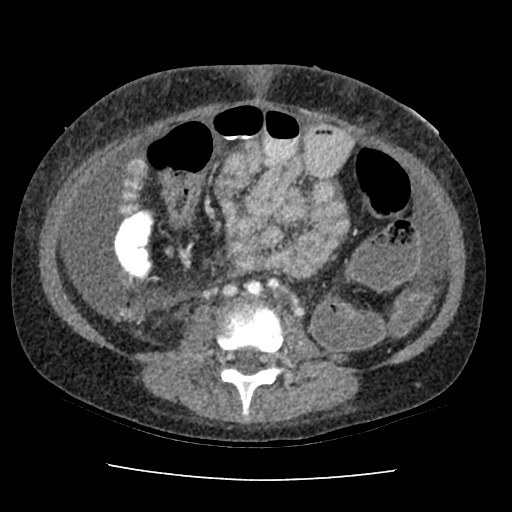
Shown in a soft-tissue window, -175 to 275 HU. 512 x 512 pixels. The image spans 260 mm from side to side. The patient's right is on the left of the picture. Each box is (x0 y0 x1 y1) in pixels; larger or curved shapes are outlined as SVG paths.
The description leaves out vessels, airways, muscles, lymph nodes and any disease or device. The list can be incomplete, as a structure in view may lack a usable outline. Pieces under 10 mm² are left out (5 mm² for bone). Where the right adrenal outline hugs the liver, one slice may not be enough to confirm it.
Axial CT image, 4-year-old male, with intravenous contrast.
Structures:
- Small intestine: outline M138 156L145 161L147 166V176L140 194L141 202L153 214V225L150 230L151 269L149 275L143 279L129 275L117 260L113 250L114 237L123 217L117 210V206L124 173L130 160Z; outline M240 103L272 106L301 118L338 126L355 139L353 150L339 173L352 221L351 231L313 276L294 280L278 269H271L234 277L228 269L225 255L227 229L213 185L226 153L238 146L240 140L220 137L210 115L219 108Z; 60.4 cm²
- Large intestine: outline M193 117L203 119L210 126L217 138V148L205 173L191 225L186 230L174 231L170 226L160 187L147 162L144 147L168 126Z; outline M414 285L429 288L434 302L404 337L388 335L362 351L340 353L326 348L311 332L312 313L319 302L330 293L340 294L356 306L377 312L387 320L395 296Z; outline M363 145L393 154L408 170L414 187L411 206L403 216L412 220L417 230L419 268L410 280L382 294L355 283L343 273L353 250L392 220L372 216L358 193L352 162L354 154Z; 46.3 cm²
- Bones: outline M257 308H266L272 311L277 318L282 337L281 345L274 352L263 351L254 345L240 346L235 349H224L218 342V339L220 337L227 338L230 336L228 332L231 330L228 326L231 322V317L241 313L244 318L247 315L250 316L251 314L249 312L251 310L254 313Z; outline M271 368H276L280 371L270 384H260L254 389L247 408V413H244L243 404L238 388L233 383L224 381L221 378V373L225 369H234L243 375H253L261 370Z
- Skin surface: outline M225 64L305 65L359 80L422 116L457 160L473 193L479 216L485 256V288L479 329L471 353L453 382L430 401L397 415L308 439L250 443L213 441L151 429L92 407L58 389L28 359L13 316L12 252L22 200L43 157L74 120L120 86L164 70Z